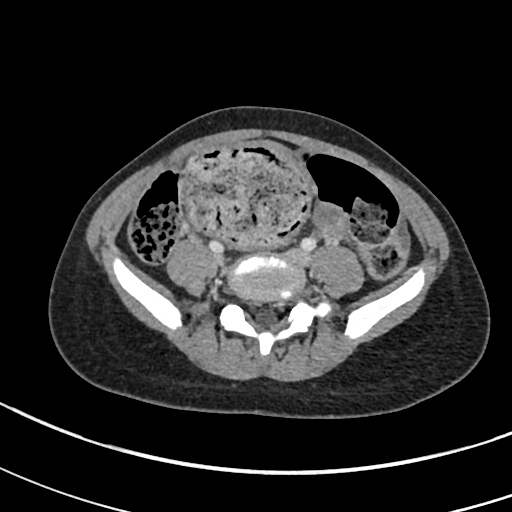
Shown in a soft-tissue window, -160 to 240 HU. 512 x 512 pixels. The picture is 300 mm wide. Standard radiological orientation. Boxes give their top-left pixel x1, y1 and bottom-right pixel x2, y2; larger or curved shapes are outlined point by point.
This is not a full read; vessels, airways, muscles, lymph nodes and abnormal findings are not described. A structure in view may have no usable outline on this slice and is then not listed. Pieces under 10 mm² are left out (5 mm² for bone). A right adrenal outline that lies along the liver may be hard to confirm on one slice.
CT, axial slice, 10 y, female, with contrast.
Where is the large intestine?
Outline [256, 138, 346, 158, 361, 164, 386, 182, 401, 206, 400, 237, 408, 250, 405, 266, 388, 279, 374, 279, 350, 235, 344, 213, 330, 203, 315, 199, 299, 233, 282, 247, 267, 250, 231, 247, 199, 232, 184, 214, 177, 241, 166, 261, 160, 265, 142, 262, 130, 248, 126, 229, 132, 210, 149, 182, 165, 167, 181, 165, 199, 150, 224, 142].
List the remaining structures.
- Bones: outline [116, 259, 119, 260, 139, 280, 168, 300, 177, 309, 181, 323, 180, 325, 175, 328, 171, 328, 160, 321, 139, 300, 122, 286, 114, 271, 114, 262]; outline [299, 303, 304, 303, 314, 309, 324, 303, 329, 307, 329, 309, 324, 315, 315, 314, 305, 331, 297, 331, 287, 337, 275, 339, 269, 352, 266, 354, 263, 354, 260, 351, 259, 339, 256, 336, 226, 329, 220, 320, 222, 310, 226, 306, 231, 304, 236, 305, 242, 310, 244, 319, 258, 335, 269, 333, 276, 337, 290, 326, 291, 322, 288, 318, 292, 309]; outline [252, 257, 265, 259, 269, 259, 272, 257, 282, 261, 285, 265, 283, 267, 278, 265, 263, 265, 251, 271, 236, 273, 236, 269, 239, 265, 243, 261]; outline [420, 270, 423, 273, 423, 284, 420, 290, 411, 299, 381, 317, 361, 335, 353, 338, 346, 333, 349, 316, 352, 312, 396, 290]
- Skin surface: outline [234, 106, 303, 110, 345, 124, 394, 157, 442, 203, 469, 250, 483, 283, 490, 313, 489, 336, 483, 354, 461, 380, 400, 411, 371, 417, 302, 420, 159, 407, 100, 389, 66, 363, 50, 331, 48, 299, 56, 265, 80, 211, 113, 174, 169, 132, 202, 114]